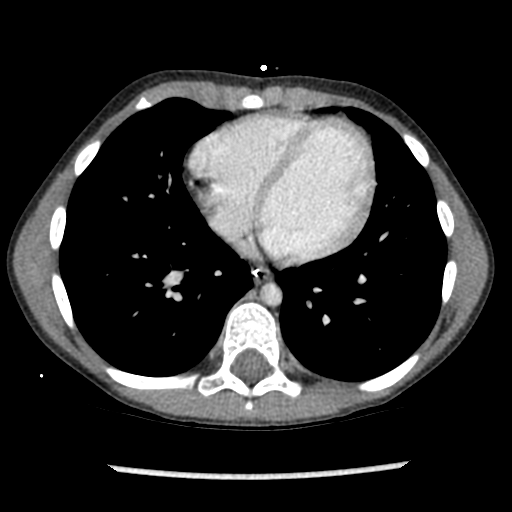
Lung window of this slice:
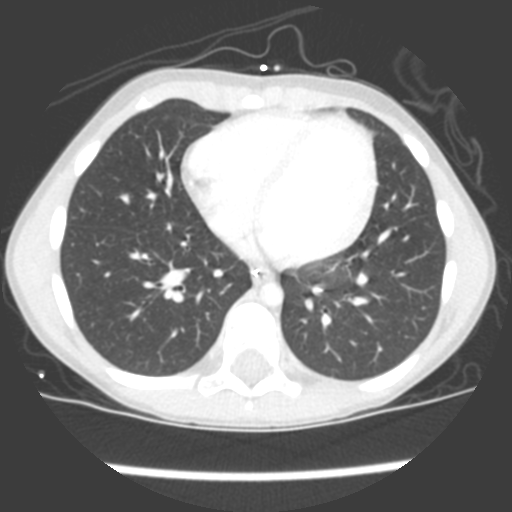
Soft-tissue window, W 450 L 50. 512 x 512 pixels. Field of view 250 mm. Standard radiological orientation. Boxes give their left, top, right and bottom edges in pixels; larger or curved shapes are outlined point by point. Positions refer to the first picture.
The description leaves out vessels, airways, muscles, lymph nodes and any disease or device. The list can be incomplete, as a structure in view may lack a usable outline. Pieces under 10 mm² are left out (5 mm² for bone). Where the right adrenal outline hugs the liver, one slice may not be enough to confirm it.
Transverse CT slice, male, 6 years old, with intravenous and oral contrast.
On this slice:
- Right lung: outline (169, 98) (190, 100) (206, 110) (229, 114) (185, 150) (181, 159) (181, 181) (207, 227) (247, 265) (251, 286) (227, 310) (217, 338) (197, 362) (172, 375) (143, 375) (113, 365) (86, 340) (74, 318) (62, 278) (60, 247) (74, 186) (101, 147) (130, 117) with a hole (168, 169) (173, 178) (169, 195) (165, 192) with a hole (134, 251) (146, 253) (148, 258) (134, 260) (129, 256) with a hole (170, 262) (175, 269) (190, 269) (178, 287) (185, 290) (180, 302) (167, 300) (160, 288) (159, 280) (169, 270)
- Heart: outline (262, 112) (348, 119) (363, 133) (372, 152) (373, 187) (364, 220) (336, 250) (296, 267) (278, 268) (260, 255) (241, 252) (231, 246) (208, 221) (186, 176) (188, 156) (201, 139) (236, 118)
- Spinal canal: outline (244, 350) (261, 351) (265, 354) (267, 358) (267, 368) (264, 375) (261, 379) (254, 383) (245, 383) (241, 381) (236, 376) (233, 369) (233, 362) (235, 358) (239, 353)
- Esophagus: left=251, top=264, right=270, bottom=283
- Left lung: outline (348, 108) (362, 110) (379, 119) (407, 147) (429, 179) (435, 199) (435, 215) (445, 238) (439, 310) (429, 332) (394, 367) (353, 381) (318, 373) (292, 352) (280, 325) (284, 291) (278, 280) (278, 274) (284, 270) (323, 260) (346, 249) (360, 235) (370, 217) (378, 185) (372, 146) (374, 134) (353, 119) (346, 111) with a hole (386, 229) (390, 234) (378, 244) (377, 238) with a hole (361, 271) (368, 277) (362, 286) (355, 282) with a hole (357, 295) (368, 302) (355, 306) (347, 299) with a hole (323, 313) (332, 319) (326, 327) (321, 324)
- Bones: outline (60, 207) (65, 212) (65, 224) (59, 244) (56, 247) (53, 247) (49, 237) (50, 223) (54, 212); outline (54, 276) (57, 276) (61, 280) (65, 289) (71, 310) (71, 325) (69, 325) (66, 322) (57, 304) (54, 291) (52, 288) (52, 279); left=75, top=142, right=98, bottom=174; outline (109, 369) (117, 370) (128, 374) (153, 378) (183, 379) (192, 376) (194, 376) (195, 378) (190, 387) (188, 386) (184, 388) (180, 387) (162, 389) (138, 389) (132, 388) (116, 381) (107, 371); left=136, top=97, right=150, bottom=108; outline (247, 303) (258, 304) (273, 318) (276, 327) (275, 337) (278, 343) (277, 364) (272, 365) (256, 348) (247, 347) (236, 354) (229, 366) (229, 371) (245, 385) (247, 393) (238, 393) (231, 388) (224, 387) (205, 396) (198, 390) (198, 385) (203, 378) (215, 374) (222, 365) (223, 342) (226, 337) (229, 316) (234, 309); left=242, top=95, right=263, bottom=107; outline (277, 370) (280, 371) (288, 380) (297, 384) (300, 387) (299, 393) (294, 397) (280, 390) (270, 390) (261, 395) (255, 394) (253, 392) (254, 387) (263, 379) (271, 376); outline (414, 356) (417, 357) (415, 363) (395, 383) (375, 391) (369, 391) (362, 387) (365, 383) (386, 374); left=404, top=135, right=428, bottom=165; left=437, top=201, right=454, bottom=235; left=442, top=262, right=456, bottom=301
- Skin surface: outline (178, 69) (245, 75) (316, 76) (348, 81) (388, 98) (419, 126) (439, 151) (481, 219) (489, 237) (494, 263) (491, 287) (478, 317) (459, 345) (441, 363) (396, 397) (368, 409) (317, 425) (235, 430) (176, 423) (127, 406) (65, 363) (41, 341) (20, 309) (5, 267) (8, 244) (22, 212) (74, 139) (120, 90) (147, 74)